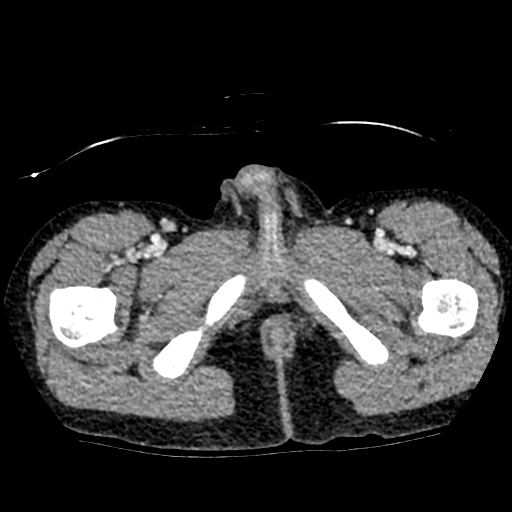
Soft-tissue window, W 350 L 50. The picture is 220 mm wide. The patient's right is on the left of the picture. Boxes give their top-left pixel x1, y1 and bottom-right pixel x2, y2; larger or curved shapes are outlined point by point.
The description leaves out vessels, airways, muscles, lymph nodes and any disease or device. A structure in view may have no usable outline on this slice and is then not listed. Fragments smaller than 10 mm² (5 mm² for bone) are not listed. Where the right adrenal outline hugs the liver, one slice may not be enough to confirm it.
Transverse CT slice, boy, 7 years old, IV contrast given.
Outlined structures:
The gonad (testis) is at x1=222 y1=182 x2=231 y2=194. The right proximal femur is at outline [74, 286, 94, 289, 107, 288, 116, 298, 113, 330, 78, 346, 67, 345, 56, 336, 52, 327, 50, 309, 52, 296, 57, 290]. Left proximal femur: outline [439, 280, 454, 280, 467, 284, 474, 290, 476, 295, 477, 310, 475, 319, 466, 331, 457, 335, 426, 331, 419, 322, 419, 317, 424, 308, 422, 289, 428, 282]. The other bones are at outline [200, 329, 200, 340, 183, 372, 172, 378, 161, 375, 153, 365, 154, 359, 159, 353, 175, 337, 180, 334, 188, 331, 197, 331]; outline [238, 275, 244, 278, 243, 289, 240, 294, 229, 307, 229, 309, 219, 319, 211, 324, 207, 323, 206, 316, 213, 295, 226, 281]; outline [311, 279, 316, 280, 327, 288, 341, 303, 348, 315, 381, 343, 388, 354, 385, 361, 373, 364, 368, 363, 362, 358, 347, 336, 318, 307, 306, 290, 305, 282]. Skin surface: outline [259, 165, 294, 176, 327, 200, 378, 190, 444, 190, 472, 203, 510, 237, 511, 272, 507, 298, 510, 303, 487, 363, 465, 401, 445, 423, 421, 433, 245, 451, 158, 449, 87, 435, 68, 426, 49, 405, 30, 375, 3, 304, 8, 279, 29, 241, 60, 212, 90, 201, 155, 201, 200, 214, 213, 205, 220, 192, 218, 186, 225, 177, 230, 178, 244, 168].